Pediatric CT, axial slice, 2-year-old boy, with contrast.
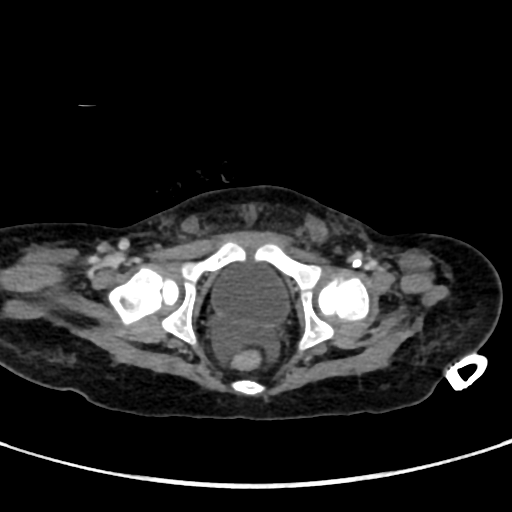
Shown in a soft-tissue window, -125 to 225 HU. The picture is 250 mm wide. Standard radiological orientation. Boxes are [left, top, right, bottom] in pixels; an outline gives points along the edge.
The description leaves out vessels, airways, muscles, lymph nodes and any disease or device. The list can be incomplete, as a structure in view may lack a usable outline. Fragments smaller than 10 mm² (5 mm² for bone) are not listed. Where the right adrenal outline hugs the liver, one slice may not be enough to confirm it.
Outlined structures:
- Urinary bladder: outline 237,262 265,263 277,275 288,297 288,310 280,323 273,326 257,325 226,319 216,313 212,303 214,284 227,267
- Rectum: outline 247,349 256,350 259,353 260,364 256,368 251,370 239,370 232,368 232,357 236,353
- Right proximal femur: outline 142,269 155,273 162,281 165,278 172,280 177,289 177,296 172,304 162,301 159,308 155,311 147,313 131,322 124,323 110,300 109,295 116,288 128,283
- Left femoral head: outline 339,277 342,277 346,281 354,278 363,285 368,299 368,310 363,317 358,319 347,319 339,316 335,312 327,314 322,310 319,303 320,293 327,285
- Other bones: outline 186,283 191,284 194,288 194,300 191,309 191,329 194,337 194,341 192,343 190,340 186,341 172,332 166,330 162,325 162,322 182,305 186,296; outline 228,243 234,244 239,247 244,252 244,258 241,260 237,259 230,261 214,270 204,270 199,274 194,281 184,276 183,268 191,267 205,261; [233, 381, 262, 393]; outline 269,245 276,246 290,259 300,264 318,268 320,271 315,283 309,288 302,289 291,275 288,275 283,272 267,260 257,259 257,251 260,248; outline 307,292 311,293 311,308 313,312 321,321 326,323 332,329 333,332 331,336 313,345 302,348 300,346 305,333 306,326 303,305 303,294
- Outer skin contour: outline 253,184 296,190 383,232 441,234 476,248 495,268 503,295 499,318 487,343 451,365 433,392 414,407 391,413 322,416 293,421 188,419 114,413 72,393 33,385 1,369 1,227 30,222 87,222 118,227 142,220 204,192